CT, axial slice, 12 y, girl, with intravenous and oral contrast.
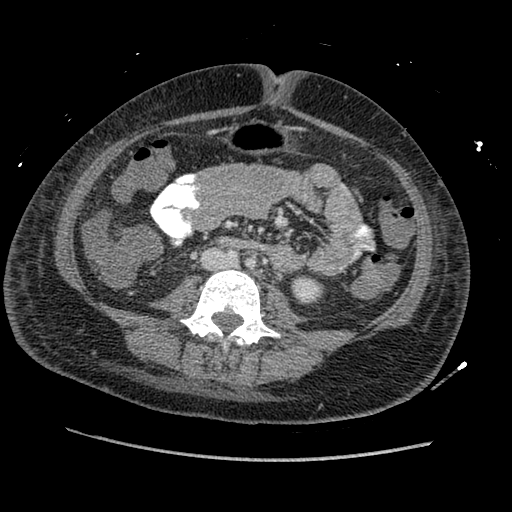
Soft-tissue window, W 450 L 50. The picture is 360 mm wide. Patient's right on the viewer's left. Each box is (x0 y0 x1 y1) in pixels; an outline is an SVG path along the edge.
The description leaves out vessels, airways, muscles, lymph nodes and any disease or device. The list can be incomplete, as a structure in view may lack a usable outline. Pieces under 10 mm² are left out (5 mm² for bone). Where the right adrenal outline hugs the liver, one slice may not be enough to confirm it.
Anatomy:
[{"structure": "stomach", "location": ["outline M253 121L269 124L280 129L285 135L286 144L277 151L265 154H248L233 148L229 143L232 132L238 126Z"], "area": "7.5 cm²"},
{"structure": "small intestine", "location": ["outline M225 164H257L296 172L312 164L333 167L341 182L352 192L363 221L375 232L374 248L364 251L349 269L336 275H325L307 264L279 274L265 254L227 248L216 242L219 236L229 235L274 244L283 241L297 252H314L325 235L326 221L289 197L277 201L266 220L233 216L215 230L195 233L182 245L174 243L150 214L155 197L184 174Z"], "area": "70.8 cm²"},
{"structure": "large intestine", "location": ["outline M97 214L110 216L118 214L132 225H144L153 229L161 238L163 244L161 254L148 261L137 272L133 284L129 287L122 289L108 287L99 280L90 267L82 244V228L89 218Z", "outline M158 140L169 142L176 153V164L169 180L159 189L141 192L126 203L119 202L111 191L113 180L123 171L134 149Z", "outline M383 194L397 196L414 206L415 229L394 282L379 297L361 299L351 292V281L360 269L362 261L377 249L382 240L383 233L378 223L377 203Z"], "area": "52.7 cm²"},
{"structure": "left kidney", "location": ["outline M298 276H309L319 281L324 288V292L321 298L312 303H303L298 301L291 291V282Z"], "area": "3.7 cm²"},
{"structure": "bones", "location": ["outline M226 270L241 272L253 281L258 290L261 321L279 336L264 335L250 344L238 343L236 340L239 336L230 334L242 326L244 319L228 304L223 311L214 312L209 317L210 324L220 329L222 333L220 336L214 332H208L203 336L193 333L181 321L191 317L194 313L206 282L214 274Z"]},
{"structure": "skin surface", "location": ["outline M223 64H259L278 72H314L354 88L384 109L406 130L447 188L467 241V303L440 377L406 402L367 417L298 426L247 425L168 415L139 407L60 375L35 361L17 342L1 294V276L18 224L42 180L79 138L125 102L181 74Z"]}]